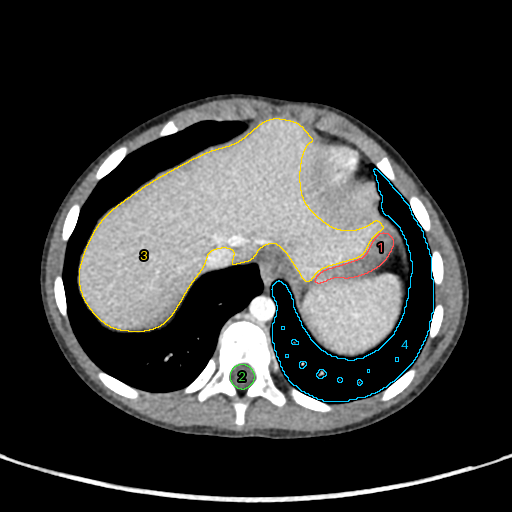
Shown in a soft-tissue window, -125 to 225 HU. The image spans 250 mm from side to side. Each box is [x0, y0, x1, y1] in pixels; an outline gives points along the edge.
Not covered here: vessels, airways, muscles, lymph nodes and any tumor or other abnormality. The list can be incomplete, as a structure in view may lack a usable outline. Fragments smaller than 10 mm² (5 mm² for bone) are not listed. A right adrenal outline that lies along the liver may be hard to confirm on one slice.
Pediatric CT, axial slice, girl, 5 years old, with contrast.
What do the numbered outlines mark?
1: stomach
2: spinal canal
3: liver
4: left lung
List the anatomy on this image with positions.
- Spinal canal: [230, 364, 254, 389]
- Right lung: outline 199,122 235,122 244,127 222,141 210,143 159,169 103,210 95,218 75,266 75,289 87,313 102,330 125,338 152,338 165,332 178,319 192,289 203,276 230,268 256,266 261,290 222,323 205,366 182,387 151,391 105,371 78,340 70,322 64,288 66,251 84,205 103,178 129,154
- Left lung: outline 374,168 409,205 423,231 431,256 433,312 417,356 394,381 365,397 323,401 293,385 280,366 272,342 272,323 277,306 271,289 278,280 286,285 302,326 310,338 332,356 348,360 362,358 377,350 394,333 406,305 412,262 400,228 382,211 382,196
- Heart: outline 316,142 341,144 360,154 362,165 372,179 378,196 377,213 371,221 358,227 339,227 324,219 307,202 302,190 303,159 307,148
- Esophagus: [260, 259, 283, 284]
- Liver: outline 273,118 298,123 312,138 301,158 299,181 305,203 319,218 341,230 355,230 375,220 383,226 363,254 324,267 311,280 305,281 287,254 275,243 264,245 253,258 236,264 232,264 234,253 231,249 217,248 207,255 202,269 176,309 160,326 128,331 110,327 101,321 85,302 79,285 84,251 101,220 118,204 158,177 206,152 237,142 259,124
- Spleen: outline 384,273 395,275 401,285 398,312 387,332 375,344 356,353 343,353 327,346 304,316 302,302 308,292 332,280 372,277
- Stomach: outline 383,232 388,233 392,237 393,246 386,259 379,266 367,273 354,277 334,277 320,283 314,281 316,276 323,270 361,258 367,252 374,238 379,233
- Bones: [54, 278, 65, 314]; [62, 205, 78, 239]; [96, 148, 125, 178]; outline 101,373 114,378 134,390 137,393 136,397 129,398 110,389 99,377; [161, 122, 177, 134]; outline 241,321 256,325 265,334 270,354 267,365 269,376 273,386 285,400 280,406 262,395 249,396 247,394 257,377 254,368 246,361 235,364 229,372 228,379 235,390 233,395 219,391 201,401 198,396 205,385 192,392 186,391 211,360 215,367 205,384 207,385 217,374 220,369 219,357 223,333 230,325; [235, 403, 246, 424]; [292, 390, 329, 411]; [377, 158, 393, 179]; [383, 370, 414, 400]; [410, 197, 430, 230]; [430, 305, 443, 336]; [432, 252, 443, 283]
- Skin surface: outline 224,94 251,94 320,103 358,119 403,158 436,202 455,236 468,285 467,312 459,338 429,384 405,406 375,423 315,441 212,437 171,431 122,411 96,393 70,364 52,331 42,300 42,255 52,221 70,189 104,151 141,124 188,102